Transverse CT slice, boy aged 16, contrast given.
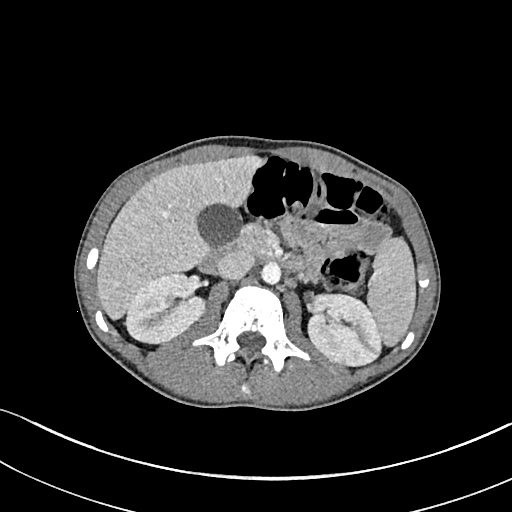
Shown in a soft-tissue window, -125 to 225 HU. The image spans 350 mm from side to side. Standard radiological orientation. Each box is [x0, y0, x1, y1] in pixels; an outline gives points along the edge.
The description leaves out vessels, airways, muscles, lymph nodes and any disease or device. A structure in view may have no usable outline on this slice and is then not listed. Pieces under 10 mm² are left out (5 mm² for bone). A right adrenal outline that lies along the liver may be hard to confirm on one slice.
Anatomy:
| Label | Position |
|---|---|
| Spinal canal | [238, 331, 264, 352] |
| Liver | outline 246,155 258,156 261,162 252,172 249,189 241,202 233,205 222,200 209,201 193,217 193,229 207,248 197,263 187,269 161,273 146,280 134,291 123,313 115,319 110,317 98,297 98,266 106,236 129,198 147,181 170,169 |
| Gallbladder | [194, 202, 243, 248] |
| Spleen | outline 397,237 406,243 411,254 415,301 413,314 403,336 396,343 388,346 382,340 368,304 368,293 378,251 388,240 |
| Pancreas | [238, 222, 268, 256] |
| Duodenum | outline 235,242 237,242 239,250 229,252 219,260 216,267 217,275 204,273 198,269 200,259 206,251 212,249 218,250 225,248; [281, 251, 303, 272] |
| Small intestine | outline 321,206 335,210 351,210 368,222 389,226 392,233 371,255 363,248 355,246 340,255 325,256 319,265 315,283 303,271 305,265 303,253 288,247 276,222 290,214 313,212 |
| Large intestine | outline 270,154 369,184 392,207 394,216 391,222 370,221 349,208 326,205 312,211 288,213 276,220 249,215 243,203 250,191 252,176; [319, 248, 370, 295] |
| Right kidney | outline 172,273 184,274 194,295 204,300 202,314 185,330 165,342 147,343 133,338 126,327 126,313 133,296 148,281 |
| Left kidney | outline 316,294 346,294 367,307 381,340 381,352 377,358 365,365 343,365 324,355 311,342 308,335 308,320 314,315 311,310 311,300 |
| Bones | [87, 248, 97, 268]; [96, 311, 107, 331]; outline 247,286 267,290 278,299 286,337 306,353 309,359 287,355 283,359 282,367 276,370 271,359 261,350 266,344 266,338 260,331 251,328 236,336 239,347 232,353 234,358 230,361 226,358 222,365 217,363 212,346 193,344 194,341 218,329 236,292; [402, 333, 413, 348]; [420, 279, 428, 287] |
| Skin surface | outline 215,136 252,136 325,144 389,176 411,194 433,243 440,290 429,333 404,366 361,393 314,409 279,411 259,407 199,407 175,401 153,390 96,343 82,317 74,281 76,253 94,206 109,185 128,169 177,146 |